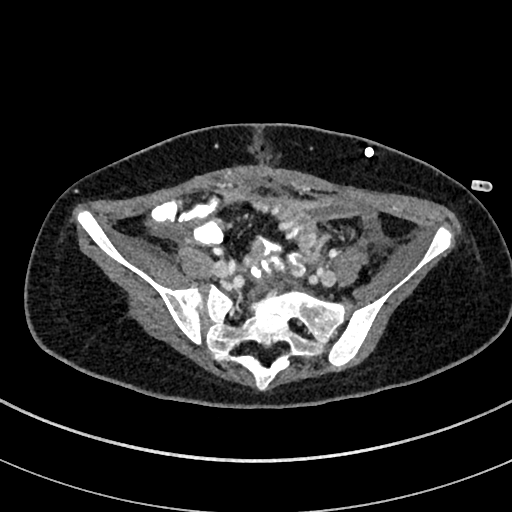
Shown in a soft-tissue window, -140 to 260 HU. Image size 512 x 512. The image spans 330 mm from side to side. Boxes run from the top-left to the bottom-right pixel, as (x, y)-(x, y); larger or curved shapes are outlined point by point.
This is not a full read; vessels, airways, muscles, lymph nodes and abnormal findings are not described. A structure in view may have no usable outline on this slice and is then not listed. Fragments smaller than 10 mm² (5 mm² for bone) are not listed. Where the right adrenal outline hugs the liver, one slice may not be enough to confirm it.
Transverse CT slice, male, 13 years old, contrast given.
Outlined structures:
| Organ or tissue | Where |
|---|---|
| Small bowel | outline (176, 200) (180, 200) (182, 204) (181, 208) (177, 209) (176, 217) (173, 222) (156, 221) (151, 217) (150, 213) (153, 208) (160, 204); outline (211, 195) (218, 197) (220, 201) (216, 208) (206, 217) (202, 219) (185, 222) (178, 221) (178, 216) (184, 210) (190, 209) (197, 203) (206, 204); outline (214, 218) (221, 219) (224, 224) (223, 240) (218, 245) (211, 247) (205, 247) (196, 243) (193, 238) (193, 230) (198, 225); outline (250, 201) (288, 208) (309, 221) (322, 233) (330, 234) (332, 237) (320, 249) (319, 260) (316, 263) (307, 263) (306, 270) (299, 277) (276, 272) (270, 277) (255, 279) (250, 269) (242, 264) (242, 259) (251, 250) (252, 241) (257, 235) (281, 245) (283, 249) (280, 256) (283, 259) (287, 253) (297, 251) (299, 247) (294, 241) (288, 240) (278, 228) (280, 222) (275, 216) (256, 210) |
| Bone | outline (84, 211) (90, 213) (117, 252) (128, 263) (156, 283) (171, 290) (197, 289) (201, 299) (195, 307) (199, 320) (199, 343) (194, 342) (182, 331) (172, 317) (163, 298) (150, 283) (107, 254) (95, 242) (78, 220) (78, 215); outline (213, 285) (231, 301) (231, 307) (221, 322) (227, 326) (237, 328) (245, 324) (256, 314) (253, 306) (268, 297) (291, 292) (304, 293) (323, 302) (343, 306) (343, 320) (323, 343) (323, 350) (315, 355) (292, 353) (292, 346) (284, 339) (262, 343) (243, 338) (235, 342) (228, 350) (231, 356) (251, 356) (266, 369) (277, 359) (287, 356) (288, 364) (265, 387) (260, 388) (247, 367) (236, 360) (220, 360) (209, 349) (207, 334) (216, 323) (210, 317) (207, 306) with a hole (292, 316) (297, 316) (307, 326) (314, 340) (305, 339) (288, 328) (286, 322); outline (442, 227) (450, 234) (449, 245) (427, 261) (391, 292) (375, 315) (366, 336) (354, 356) (341, 365) (333, 364) (329, 358) (330, 352) (348, 326) (353, 313) (378, 300) (401, 282) (424, 258) (437, 231) |
| Body surface (skin) | outline (251, 122) (300, 124) (367, 138) (426, 162) (463, 185) (485, 207) (510, 247) (510, 325) (470, 359) (423, 381) (313, 407) (273, 410) (205, 407) (150, 397) (87, 375) (46, 352) (32, 336) (26, 321) (24, 285) (34, 242) (59, 197) (86, 175) (172, 136) (208, 126) |